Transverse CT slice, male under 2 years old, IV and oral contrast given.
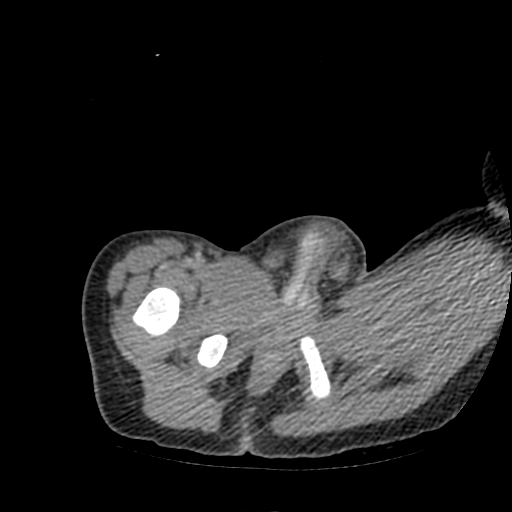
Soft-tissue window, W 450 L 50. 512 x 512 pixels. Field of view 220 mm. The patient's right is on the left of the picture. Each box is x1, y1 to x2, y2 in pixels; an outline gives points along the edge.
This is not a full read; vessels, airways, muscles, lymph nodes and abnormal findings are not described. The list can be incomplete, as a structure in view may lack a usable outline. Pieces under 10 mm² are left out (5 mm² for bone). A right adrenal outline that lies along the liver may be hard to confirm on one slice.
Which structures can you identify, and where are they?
| Structure | Location |
|---|---|
| Rectum | outline [267, 347, 276, 347, 286, 351, 288, 354, 287, 364, 280, 377, 270, 388, 261, 393, 250, 394, 248, 392, 248, 385, 254, 358, 260, 350] |
| Right proximal femur | outline [158, 286, 168, 286, 176, 291, 180, 301, 180, 315, 177, 323, 172, 328, 160, 335, 154, 336, 149, 335, 144, 329, 136, 325, 133, 316, 146, 295] |
| Other bones | outline [217, 334, 222, 335, 227, 340, 225, 349, 219, 361, 214, 366, 207, 367, 199, 362, 197, 355, 202, 345, 202, 342, 206, 338]; outline [305, 337, 309, 337, 313, 340, 329, 382, 329, 392, 327, 395, 323, 397, 319, 398, 314, 395, 310, 388, 310, 369, 304, 353, 301, 349, 301, 340] |
| Skin surface | outline [478, 206, 486, 206, 492, 211, 497, 232, 510, 251, 505, 309, 473, 389, 462, 405, 438, 427, 388, 444, 360, 444, 329, 455, 268, 457, 250, 452, 216, 455, 181, 445, 162, 445, 151, 439, 120, 433, 106, 420, 98, 400, 96, 372, 83, 324, 86, 281, 98, 254, 106, 246, 151, 246, 160, 240, 189, 235, 228, 252, 238, 252, 282, 223, 319, 216, 338, 220, 349, 228, 363, 247, 366, 267, 373, 270, 437, 222, 460, 210] |